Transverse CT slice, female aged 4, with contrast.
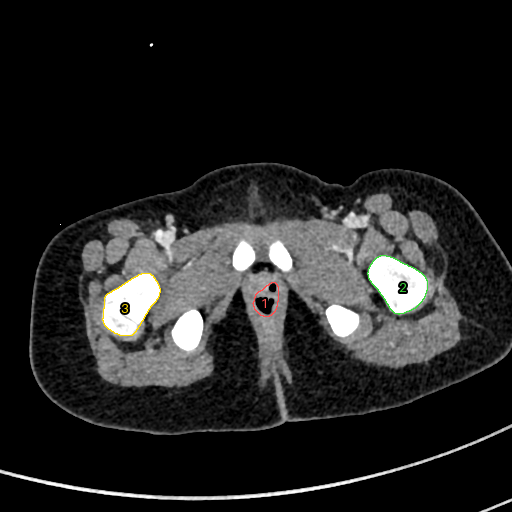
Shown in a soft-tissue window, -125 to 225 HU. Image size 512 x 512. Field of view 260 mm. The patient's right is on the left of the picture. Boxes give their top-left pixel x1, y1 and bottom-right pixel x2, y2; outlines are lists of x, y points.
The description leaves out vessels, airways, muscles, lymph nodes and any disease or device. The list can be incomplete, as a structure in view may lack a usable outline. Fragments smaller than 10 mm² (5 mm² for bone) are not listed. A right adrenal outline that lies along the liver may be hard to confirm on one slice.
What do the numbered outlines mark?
1: rectum
2: left proximal femur
3: right proximal femur
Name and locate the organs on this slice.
[{"structure": "right proximal femur", "location": ["outline [141, 273, 153, 275, 160, 288, 159, 296, 132, 335, 114, 333, 104, 325, 102, 320, 104, 297, 107, 293]"]},
{"structure": "rectum", "location": ["outline [271, 282, 275, 282, 278, 286, 277, 306, 275, 311, 271, 315, 263, 316, 260, 315, 254, 309, 252, 303, 255, 294]"]},
{"structure": "left proximal femur", "location": ["outline [380, 255, 393, 257, 415, 268, 425, 276, 427, 290, 424, 298, 415, 308, 404, 313, 394, 313, 369, 280, 367, 274, 368, 268, 372, 261]"]},
{"structure": "other bones", "location": ["outline [193, 309, 197, 311, 201, 316, 203, 323, 202, 332, 197, 345, 191, 350, 185, 350, 177, 345, 174, 341, 172, 337, 172, 330, 179, 318, 186, 312]", "outline [242, 241, 244, 241, 251, 247, 254, 252, 254, 259, 245, 269, 238, 270, 234, 267, 232, 260, 236, 248]", "outline [277, 241, 282, 244, 291, 258, 291, 266, 287, 270, 283, 270, 270, 259, 270, 247]", "outline [332, 305, 341, 306, 355, 313, 358, 316, 358, 324, 351, 333, 345, 336, 340, 336, 334, 332, 325, 312]"]},
{"structure": "outer skin contour", "location": ["outline [257, 162, 285, 164, 332, 182, 347, 182, 379, 169, 407, 169, 429, 174, 454, 187, 473, 206, 510, 256, 510, 356, 473, 377, 400, 407, 366, 415, 291, 423, 262, 431, 186, 435, 134, 433, 93, 425, 56, 405, 38, 385, 29, 351, 33, 283, 38, 262, 49, 241, 66, 226, 101, 210, 176, 190, 219, 168]"]}]